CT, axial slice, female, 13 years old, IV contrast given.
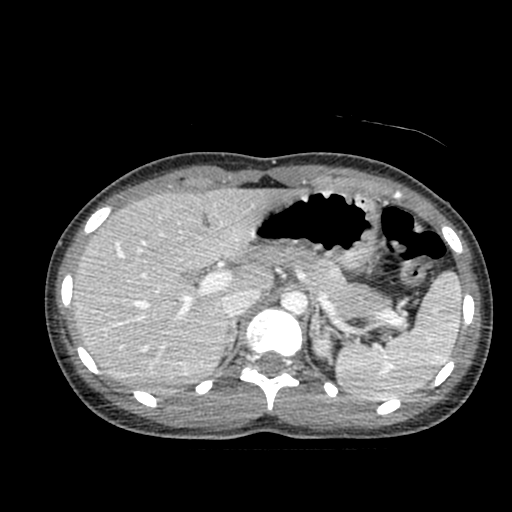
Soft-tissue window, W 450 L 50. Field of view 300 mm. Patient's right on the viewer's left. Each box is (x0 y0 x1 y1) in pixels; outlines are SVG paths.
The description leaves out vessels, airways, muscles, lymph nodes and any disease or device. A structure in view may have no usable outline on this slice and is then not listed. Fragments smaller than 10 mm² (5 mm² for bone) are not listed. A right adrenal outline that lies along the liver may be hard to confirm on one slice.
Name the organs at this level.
Liver, right adrenal gland, pancreas, stomach, spinal canal, left adrenal gland, left kidney, spleen and large intestine.
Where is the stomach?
Outline M313 189L360 194L377 203L380 252L376 273H345L334 261L304 245L250 243L256 224L266 211L284 201L307 195Z.
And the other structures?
- Liver: outline M230 188L310 190L265 210L258 217L242 254L218 259L199 269L182 271L179 276L194 287L198 297H203L226 290L237 267L248 262L261 263L273 274L271 290L252 287L220 296L228 324L227 338L219 363L203 380L177 393L162 394L140 391L112 379L88 351L74 314V285L88 241L108 218L140 199Z
- Right adrenal gland: (225 320 237 354)
- Pancreas: outline M268 244L305 247L335 264L348 282L365 284L389 296L392 306L383 307L375 314L345 321L338 314L330 297L324 291L310 285L302 267L281 265L269 267L257 260L237 264L230 259L243 255L250 245Z
- Spinal canal: outline M270 351L278 353L283 361L282 370L277 375L272 376L266 375L261 372L258 368V361L260 357L263 354Z
- Left adrenal gland: (309 303 319 337)
- Left kidney: outline M319 337H326L332 341L334 350L329 357H322L317 355L312 350L313 341Z
- Spleen: outline M447 270L455 272L459 279V328L454 346L435 376L419 391L403 398L375 402L345 393L335 373L341 348L363 343L372 351L383 352L388 342L413 328L426 293L436 278Z
- Large intestine: outline M388 204L400 206L416 214L441 235L448 249L447 257L432 269L426 281L413 289L406 288L401 283L400 261L382 252L380 208Z
- Bones: outline M67 275H69L72 279V296L70 302L66 306L64 305L61 298V285L64 278Z; (77 347 100 373); outline M104 207H108L110 209L107 217L93 231L87 233L84 230L87 221L95 212Z; (134 391 156 407); (196 380 212 394); outline M246 367L257 370L259 373L264 375L268 379L274 378L285 372L297 380L298 384L296 386L281 387L276 392L271 409H268L266 396L263 390L257 384L245 381L240 378L242 370Z; outline M270 309L282 310L292 314L300 327L302 337L301 345L292 355L284 356L273 350H268L260 354L252 349L249 344L246 337L248 325L256 316Z; (324 382 337 397); (377 399 400 414); (433 361 454 385); outline M444 226L451 228L458 237L462 246V250L460 252L455 251L443 236L442 228Z; outline M466 295L471 296L474 302V313L471 322L468 324L464 322L463 317V300Z
- Skin surface: outline M183 152H236L254 157H278L297 152L356 154L406 172L446 200L467 223L479 244L493 297L489 352L481 375L465 402L432 427L401 435L367 438H297L263 428L231 438L164 437L117 427L93 413L68 384L48 338L44 285L52 251L76 213L104 187L147 162Z